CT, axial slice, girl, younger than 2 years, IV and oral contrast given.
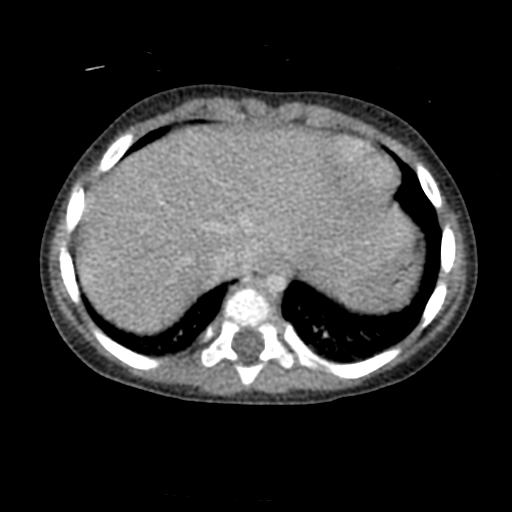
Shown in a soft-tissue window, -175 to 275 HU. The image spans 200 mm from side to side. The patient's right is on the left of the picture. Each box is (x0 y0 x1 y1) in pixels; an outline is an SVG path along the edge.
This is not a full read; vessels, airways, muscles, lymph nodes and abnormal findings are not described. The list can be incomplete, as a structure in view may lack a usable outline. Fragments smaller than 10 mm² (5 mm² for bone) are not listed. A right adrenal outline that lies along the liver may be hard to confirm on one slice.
Structures:
| Organ or tissue | Where |
|---|---|
| Spinal canal | outline M242 328H252L261 334L262 347L260 351L253 356H241L235 352L232 346L233 335Z |
| Right lung | (137 133 158 146); outline M216 289H218L221 293V298L217 311L202 328L192 333H189L184 327V319L186 315L204 295Z |
| Left lung | outline M397 159L414 172L435 212L441 234L435 283L417 322L405 336L370 355L340 359L306 342L284 317L282 301L288 287L299 281L358 316H386L410 304L424 273L426 240L421 228L396 196L401 183Z |
| Heart | outline M326 131L362 138L392 160L397 169L398 182L394 192L385 202L371 211L359 212L338 201L326 181L316 150L318 136Z |
| Esophagus | (263 255 289 271) |
| Liver | outline M252 125L313 132L317 164L335 201L345 210L360 215L374 213L393 203L413 227V246L354 283L348 289L345 301L314 284L285 254L271 251L226 268L216 282L200 292L172 323L161 329L135 331L114 323L88 297L78 270V230L91 190L123 161L170 134L193 127Z |
| Stomach | outline M407 252L414 253L416 257V272L411 287L402 301L384 309H367L357 305L349 298V293L355 286Z |
| Bones | (60 247 77 301); (66 189 84 230); outline M95 332L100 333L113 342L138 355L155 361L157 363L156 366L148 369H140L127 364L108 351L96 337Z; (100 135 131 170); outline M248 288L261 296L267 304L268 311L266 316L255 325L249 323L245 325L240 323L237 324L238 329L233 334L230 344L231 349L236 355L235 359L222 357L213 365L206 366L202 362L203 351L208 349L219 337L224 322H233L235 320L231 316L226 315L228 301L237 292Z; (237 364 262 384); outline M264 324H270L275 328L276 339L285 351L291 355L293 362L289 367H285L276 357L270 358L265 361L260 358V354L265 347V343L263 334L258 328Z; outline M288 325L291 327L299 340L315 356L329 364H354L392 350H397L398 352L389 361L362 376L355 378H345L333 373L325 365L317 361L315 362V366L302 364L296 351L284 337V333Z; (418 165 441 206); (423 283 446 325); (441 227 455 272) |
| Skin surface | outline M194 84L342 94L392 112L427 142L453 178L467 209L476 244L477 276L471 302L461 323L426 365L391 385L326 402L298 405L207 403L167 397L109 379L85 364L66 344L49 313L40 278L41 241L52 204L80 156L123 112L158 92Z |